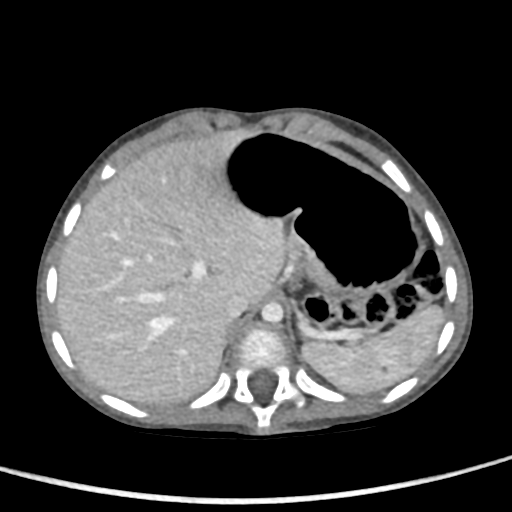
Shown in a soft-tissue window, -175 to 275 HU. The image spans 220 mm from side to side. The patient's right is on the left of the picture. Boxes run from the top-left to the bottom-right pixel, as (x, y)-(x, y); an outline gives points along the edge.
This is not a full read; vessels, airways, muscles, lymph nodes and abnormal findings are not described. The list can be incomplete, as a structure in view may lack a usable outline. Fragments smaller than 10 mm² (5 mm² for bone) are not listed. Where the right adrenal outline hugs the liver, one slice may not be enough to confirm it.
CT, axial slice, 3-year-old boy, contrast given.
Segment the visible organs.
[{"structure": "spinal canal", "location": ["(250, 372)-(274, 396)"]},
{"structure": "liver", "location": ["outline (244, 129) (247, 131) (225, 153) (223, 180) (230, 197) (243, 212) (265, 222) (283, 225) (283, 260) (277, 277) (256, 301) (249, 301) (238, 293) (227, 301) (228, 329) (219, 371) (212, 384) (201, 393) (173, 403) (148, 403) (103, 389) (75, 361) (58, 320) (60, 261) (74, 226) (92, 198) (145, 152) (179, 140)"]},
{"structure": "spleen", "location": ["outline (435, 304) (443, 311) (443, 322) (432, 351) (414, 372) (391, 385) (359, 394) (347, 393) (316, 371) (302, 355) (301, 348) (306, 342) (353, 346) (410, 320)"]},
{"structure": "stomach", "location": ["outline (268, 129) (285, 132) (337, 154) (383, 179) (405, 196) (417, 229) (420, 249) (401, 277) (385, 287) (365, 292) (340, 293) (319, 287) (306, 273) (304, 246) (291, 232) (293, 218) (290, 216) (283, 221) (263, 219) (237, 203) (224, 174) (228, 153) (243, 137)"]},
{"structure": "large intestine", "location": ["outline (427, 245) (434, 246) (438, 252) (444, 277) (444, 293) (406, 319) (389, 320) (375, 327) (364, 322) (348, 325) (341, 320) (318, 327) (304, 314) (302, 298) (309, 292) (361, 295) (389, 288) (410, 271)"]},
{"structure": "bones", "location": ["(46, 267)-(56, 302)", "(52, 332)-(73, 367)", "(64, 204)-(80, 235)", "(102, 395)-(146, 417)", "outline (222, 373) (226, 374) (229, 377) (229, 386) (224, 395) (205, 406) (197, 408) (191, 407) (191, 404) (194, 401) (206, 393) (216, 384)", "outline (254, 331) (268, 332) (275, 335) (283, 346) (284, 358) (281, 363) (276, 363) (270, 367) (255, 365) (248, 368) (250, 371) (246, 378) (246, 384) (252, 396) (252, 400) (250, 402) (244, 402) (237, 400) (235, 397) (238, 386) (236, 373) (238, 370) (247, 367) (247, 359) (244, 357) (246, 351) (244, 348) (248, 334)", "outline (278, 366) (284, 366) (287, 368) (289, 373) (288, 381) (297, 391) (297, 394) (295, 396) (280, 401) (269, 417) (269, 424) (266, 426) (259, 426) (258, 417) (252, 408) (256, 406) (264, 409) (277, 402) (273, 396) (279, 381) (279, 376) (275, 370)", "outline (301, 369) (311, 380) (318, 385) (341, 395) (343, 399) (341, 401) (325, 400) (304, 391) (296, 381) (296, 375)", "(382, 160)-(409, 191)", "(383, 378)-(416, 402)", "(425, 211)-(442, 244)", "(438, 322)-(453, 353)", "(445, 267)-(456, 301)"]},
{"structure": "skin surface", "location": ["outline (192, 107) (239, 111) (310, 108) (337, 114) (379, 134) (418, 173) (441, 205) (456, 234) (467, 263) (472, 290) (472, 320) (463, 350) (452, 367) (426, 392) (406, 406) (371, 420) (296, 437) (254, 439) (223, 433) (127, 425) (91, 406) (65, 382) (45, 348) (36, 305) (38, 267) (53, 222) (75, 183) (113, 141) (152, 118)"]}]